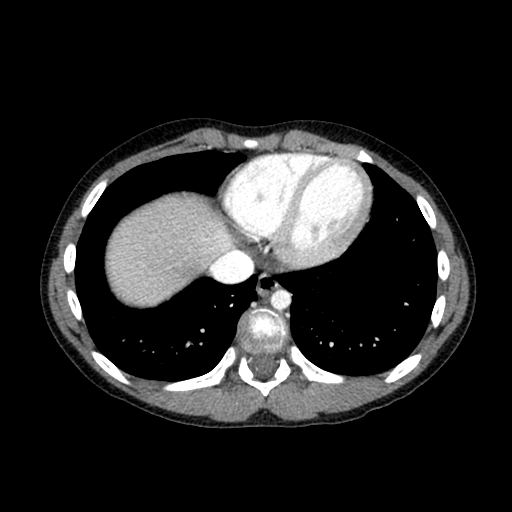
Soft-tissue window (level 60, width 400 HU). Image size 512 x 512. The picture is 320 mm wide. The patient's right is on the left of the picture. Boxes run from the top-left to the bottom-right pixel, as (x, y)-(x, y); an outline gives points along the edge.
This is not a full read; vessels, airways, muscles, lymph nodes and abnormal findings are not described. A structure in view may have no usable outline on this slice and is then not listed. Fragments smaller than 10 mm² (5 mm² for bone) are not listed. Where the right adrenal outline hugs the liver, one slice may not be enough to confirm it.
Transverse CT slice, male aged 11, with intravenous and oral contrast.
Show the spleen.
At (363, 269)-(375, 287).
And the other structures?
- Right lung: outline (196, 152) (240, 154) (243, 160) (226, 173) (212, 192) (171, 189) (135, 205) (120, 216) (103, 244) (101, 270) (107, 291) (122, 307) (143, 312) (159, 308) (199, 280) (210, 279) (224, 286) (237, 286) (254, 277) (255, 298) (239, 314) (229, 344) (208, 371) (179, 379) (143, 377) (119, 367) (92, 337) (76, 288) (76, 249) (96, 203) (120, 177) (144, 164) with a hole (188, 338) (195, 346) (185, 349) (183, 345)
- Liver: outline (177, 191) (213, 199) (231, 233) (233, 245) (213, 259) (205, 271) (161, 303) (145, 308) (127, 305) (114, 295) (106, 276) (105, 250) (110, 234) (116, 224) (133, 210)
- Heart: outline (284, 152) (355, 161) (371, 182) (372, 201) (363, 227) (340, 255) (294, 271) (273, 271) (257, 263) (241, 248) (220, 204) (219, 189) (235, 167) (262, 154)
- Spinal canal: outline (263, 352) (273, 354) (276, 361) (275, 370) (266, 379) (261, 379) (257, 377) (253, 373) (251, 367) (252, 358) (255, 355)
- Esophagus: outline (263, 272) (271, 274) (276, 283) (274, 291) (267, 297) (260, 296) (256, 290) (258, 278)
- Left lung: outline (368, 164) (385, 173) (419, 209) (435, 249) (435, 298) (423, 333) (402, 359) (372, 373) (342, 373) (317, 365) (296, 343) (292, 334) (294, 294) (279, 278) (330, 264) (357, 240) (372, 217) (376, 200) (375, 186) (365, 167) with a hole (369, 268) (377, 276) (367, 288) (363, 276) with a hole (375, 335) (380, 341) (373, 348) (371, 343)
- Bones: outline (70, 244) (72, 244) (75, 248) (75, 259) (73, 268) (68, 272) (64, 267) (63, 256) (66, 248); outline (70, 290) (75, 294) (79, 303) (81, 312) (79, 319) (74, 315) (68, 303) (67, 293); outline (101, 182) (105, 182) (105, 186) (102, 192) (91, 209) (85, 215) (82, 215) (82, 207) (87, 197) (92, 190); outline (93, 352) (102, 355) (111, 362) (124, 377) (127, 383) (120, 381) (103, 369) (94, 359) (92, 354); outline (231, 348) (234, 351) (233, 361) (224, 370) (222, 377) (217, 383) (210, 386) (190, 390) (174, 391) (166, 389) (166, 387) (171, 384) (196, 378) (210, 372); outline (242, 358) (245, 359) (247, 366) (252, 373) (251, 379) (254, 381) (265, 383) (275, 380) (275, 373) (280, 366) (280, 361) (283, 359) (287, 364) (290, 372) (282, 381) (274, 386) (266, 395) (264, 395) (259, 389) (243, 380) (239, 374) (238, 372); (244, 140)-(257, 146); outline (264, 315) (271, 318) (276, 324) (279, 319) (283, 325) (285, 333) (282, 335) (281, 332) (278, 330) (276, 333) (269, 336) (265, 333) (261, 334) (258, 337) (255, 336) (251, 327) (252, 319); (259, 309)-(277, 316); outline (292, 347) (295, 347) (305, 359) (318, 368) (339, 376) (342, 380) (337, 383) (326, 383) (310, 380) (303, 372) (302, 368) (292, 359); (357, 151)-(371, 161); outline (418, 354) (420, 358) (415, 367) (394, 381) (386, 381) (390, 373) (400, 363) (409, 357); outline (419, 196) (422, 197) (429, 204) (434, 213) (434, 227) (432, 227) (428, 223) (418, 205) (417, 199); outline (441, 296) (443, 296) (445, 299) (445, 305) (442, 317) (438, 324) (435, 326) (431, 318) (432, 311) (436, 301); outline (441, 251) (445, 253) (449, 262) (449, 273) (445, 279) (442, 279) (438, 273) (438, 255)
- Skin surface: outline (202, 117) (248, 126) (290, 120) (321, 120) (351, 126) (395, 148) (430, 178) (447, 202) (467, 242) (475, 272) (476, 293) (473, 314) (462, 339) (427, 380) (406, 396) (351, 421) (301, 427) (214, 428) (171, 421) (139, 409) (98, 387) (71, 361) (47, 324) (40, 297) (44, 251) (62, 207) (80, 179) (102, 157) (126, 140) (165, 122)